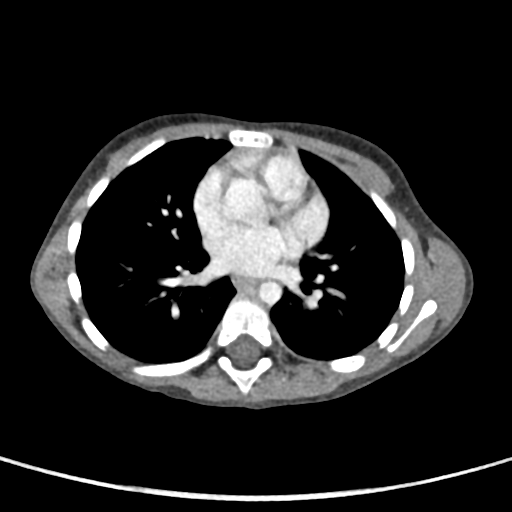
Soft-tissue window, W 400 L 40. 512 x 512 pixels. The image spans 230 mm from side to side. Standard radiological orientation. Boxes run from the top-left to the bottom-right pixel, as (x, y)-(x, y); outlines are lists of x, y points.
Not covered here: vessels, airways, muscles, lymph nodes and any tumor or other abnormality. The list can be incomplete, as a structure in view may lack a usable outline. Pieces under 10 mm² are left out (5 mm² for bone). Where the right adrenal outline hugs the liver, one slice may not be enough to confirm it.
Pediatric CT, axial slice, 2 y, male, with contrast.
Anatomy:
Right lung: outline (187, 138) (224, 140) (230, 147) (207, 168) (192, 198) (200, 245) (208, 261) (195, 273) (176, 265) (176, 275) (158, 281) (163, 288) (160, 294) (164, 296) (168, 289) (176, 287) (205, 287) (224, 277) (229, 279) (235, 292) (200, 350) (185, 359) (145, 361) (113, 346) (92, 321) (82, 296) (76, 251) (86, 216) (111, 182) (162, 146) with a hole (172, 299) (180, 309) (176, 320) (169, 310). Heart at outline (251, 152) (281, 153) (293, 158) (319, 191) (328, 213) (320, 238) (274, 276) (256, 277) (220, 267) (201, 244) (196, 218) (194, 196) (206, 173) (227, 158). Spinal canal at (229, 335)-(260, 368). The esophagus is at (238, 277)-(265, 287). Left lung: outline (304, 152) (335, 168) (372, 202) (397, 238) (403, 259) (401, 295) (386, 325) (372, 341) (341, 357) (319, 358) (295, 351) (285, 342) (271, 316) (274, 306) (288, 293) (300, 300) (303, 312) (318, 310) (325, 295) (347, 300) (343, 291) (326, 283) (324, 272) (318, 272) (311, 278) (302, 273) (302, 264) (306, 260) (331, 261) (334, 257) (333, 253) (321, 250) (332, 211) (326, 196) (302, 161). Bones at (68, 223)-(80, 250); (68, 275)-(80, 298); (83, 320)-(105, 347); (88, 180)-(106, 203); outline (156, 141) (161, 142) (159, 146) (139, 159) (131, 161) (134, 155); outline (205, 352) (207, 353) (207, 356) (200, 363) (180, 373) (173, 375) (144, 375) (139, 373) (137, 370) (139, 368) (146, 366) (156, 366) (184, 362); (219, 300)-(270, 345); outline (221, 358) (226, 358) (232, 367) (239, 371) (248, 371) (253, 369) (264, 358) (269, 360) (270, 364) (251, 383) (249, 388) (244, 391) (221, 366); (230, 130)-(270, 147); (332, 356)-(363, 371); (373, 195)-(395, 223); outline (430, 300) (433, 301) (435, 304) (434, 311) (428, 316) (418, 321) (410, 333) (394, 349) (390, 350) (387, 347) (380, 344) (380, 336) (390, 325) (393, 324) (396, 326) (396, 330) (391, 341) (393, 343) (397, 342) (407, 329) (416, 322) (416, 319) (422, 307) (426, 302); (400, 286)-(413, 311); (402, 241)-(413, 271). The skin surface is at outline (176, 113) (320, 124) (357, 135) (382, 149) (397, 164) (427, 214) (459, 248) (469, 265) (471, 295) (454, 327) (413, 361) (355, 391) (325, 401) (269, 408) (211, 406) (177, 399) (128, 383) (84, 356) (58, 331) (34, 294) (31, 273) (36, 255) (64, 200) (94, 156) (127, 128) (150, 118).